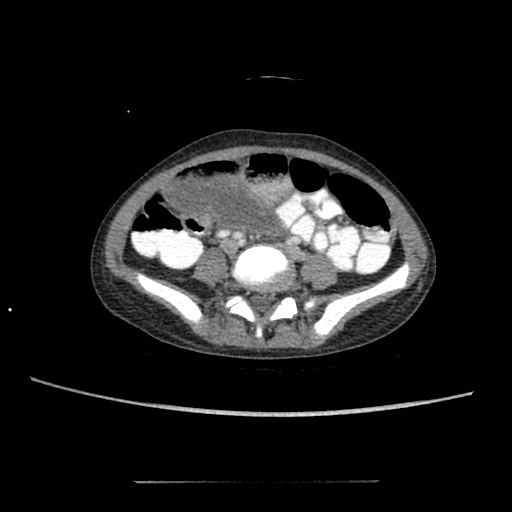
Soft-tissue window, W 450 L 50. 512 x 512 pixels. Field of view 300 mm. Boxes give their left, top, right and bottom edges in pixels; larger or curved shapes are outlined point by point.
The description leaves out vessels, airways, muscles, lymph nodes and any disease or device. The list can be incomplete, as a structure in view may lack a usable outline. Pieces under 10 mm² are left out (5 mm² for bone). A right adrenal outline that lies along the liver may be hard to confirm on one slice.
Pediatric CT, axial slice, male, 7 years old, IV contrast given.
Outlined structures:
- Large bowel: outline (261, 151) (279, 152) (289, 157) (288, 173) (293, 188) (282, 199) (270, 205) (249, 190) (270, 215) (279, 229) (277, 232) (265, 235) (221, 224) (216, 216) (216, 198) (211, 229) (200, 239) (203, 250) (192, 266) (171, 268) (157, 259) (140, 255) (133, 248) (130, 228) (136, 214) (144, 201) (175, 173) (199, 162) (238, 158)
- Small bowel: outline (294, 156) (315, 160) (351, 174) (371, 185) (385, 198) (395, 220) (396, 234) (389, 256) (379, 270) (368, 275) (338, 272) (326, 256) (280, 226) (274, 210) (294, 188) (290, 174) (290, 162)
- Bone: outline (138, 275) (142, 275) (187, 296) (197, 306) (201, 314) (199, 319) (196, 322) (187, 318) (170, 302) (146, 290) (138, 280); outline (236, 296) (239, 296) (251, 310) (254, 317) (252, 321) (242, 315) (231, 312) (231, 307) (226, 305) (229, 300); left=234, top=245, right=287, bottom=283; outline (287, 297) (292, 298) (295, 302) (296, 312) (291, 317) (282, 317) (273, 320) (270, 319) (270, 317) (282, 300); outline (405, 264) (407, 264) (408, 267) (408, 274) (405, 279) (405, 284) (402, 287) (389, 290) (357, 303) (347, 311) (326, 334) (320, 335) (317, 333) (315, 324) (321, 319) (330, 303) (342, 297) (363, 292) (379, 284)
- Body surface (skin): outline (231, 129) (296, 132) (327, 138) (361, 156) (402, 194) (424, 225) (435, 256) (431, 287) (419, 307) (402, 325) (371, 343) (339, 353) (251, 361) (205, 355) (170, 345) (120, 319) (102, 303) (92, 282) (90, 261) (96, 233) (109, 209) (137, 179) (175, 151) (210, 134)